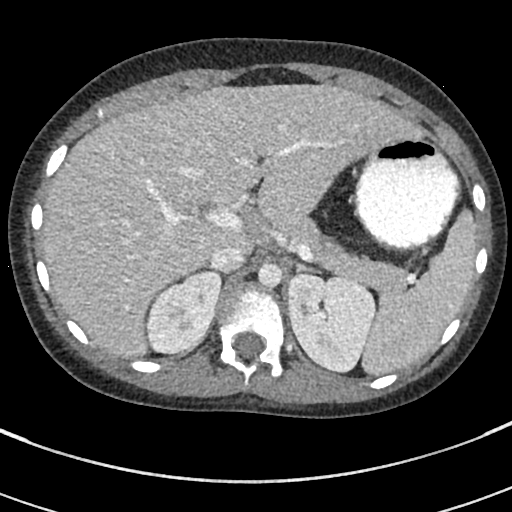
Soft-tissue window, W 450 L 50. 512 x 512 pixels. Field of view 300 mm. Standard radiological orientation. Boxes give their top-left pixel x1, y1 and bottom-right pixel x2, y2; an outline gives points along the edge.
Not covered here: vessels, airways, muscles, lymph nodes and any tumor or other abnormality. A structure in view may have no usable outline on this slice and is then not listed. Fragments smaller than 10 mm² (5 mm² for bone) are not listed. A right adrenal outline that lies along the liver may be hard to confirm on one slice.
Pediatric CT, axial slice, 7 y, boy, contrast given.
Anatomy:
- Liver: outline [304, 84, 338, 86, 369, 96, 410, 120, 424, 135, 388, 139, 345, 167, 317, 202, 282, 234, 277, 250, 253, 254, 230, 273, 208, 266, 199, 267, 159, 289, 149, 301, 144, 315, 143, 332, 148, 351, 144, 356, 126, 358, 100, 346, 58, 300, 43, 244, 46, 197, 68, 153, 96, 127, 144, 106, 223, 86]
- Right kidney: outline [201, 270, 212, 270, 221, 278, 216, 307, 207, 329, 198, 341, 183, 351, 173, 354, 155, 351, 146, 334, 146, 319, 151, 304, 165, 288, 178, 284, 187, 276]
- Vertebral canal: x1=233 y1=332 x2=265 y2=357
- Left kidney: outline [301, 273, 315, 275, 323, 281, 333, 276, 345, 278, 365, 288, 373, 298, 374, 314, 361, 353, 346, 372, 332, 371, 314, 362, 292, 329, 287, 307, 288, 284, 294, 275]
- Pancreas: outline [306, 216, 312, 218, 317, 226, 323, 248, 327, 252, 351, 254, 372, 262, 390, 262, 406, 272, 408, 278, 406, 287, 399, 293, 380, 297, 373, 287, 321, 268, 316, 263, 310, 247, 294, 239, 290, 234, 291, 229]
- Left adrenal: x1=295 y1=263 x2=321 y2=273
- Small bowel: x1=323 y1=234 x2=345 y2=253
- Stomach: outline [403, 138, 425, 139, 434, 144, 457, 173, 461, 192, 447, 223, 432, 242, 413, 251, 394, 252, 381, 247, 365, 233, 355, 213, 354, 195, 370, 154, 387, 142]
- Spleen: outline [463, 207, 467, 207, 473, 216, 475, 253, 471, 279, 455, 317, 438, 339, 411, 363, 390, 373, 367, 375, 362, 369, 361, 359, 378, 312, 378, 303, 406, 291, 428, 268, 429, 259, 444, 248, 448, 231]
- Bone: x1=32 y1=205 x2=41 y2=228; x1=37 y1=262 x2=49 y2=288; outline [62, 146, 65, 148, 65, 155, 58, 167, 51, 174, 48, 174, 46, 170, 48, 162, 52, 154]; x1=68 y1=322 x2=87 y2=342; x1=133 y1=361 x2=158 y2=372; outline [249, 292, 268, 296, 278, 309, 283, 339, 278, 351, 281, 371, 277, 375, 272, 373, 272, 366, 260, 358, 266, 347, 266, 340, 251, 329, 239, 331, 232, 337, 231, 342, 235, 359, 246, 367, 253, 366, 254, 369, 249, 375, 247, 376, 241, 370, 225, 362, 221, 357, 223, 344, 220, 331, 232, 321, 241, 307, 242, 297]; x1=372 y1=376 x2=394 y2=387; x1=442 y1=320 x2=458 y2=342; x1=473 y1=186 x2=484 y2=209; x1=476 y1=250 x2=486 y2=271
- Body surface (skin): outline [207, 38, 320, 40, 381, 52, 412, 67, 439, 87, 479, 137, 503, 194, 510, 222, 509, 254, 497, 300, 481, 336, 462, 363, 426, 394, 380, 413, 335, 419, 243, 411, 165, 409, 122, 401, 89, 388, 70, 375, 38, 340, 18, 295, 8, 247, 10, 197, 28, 148, 58, 109, 106, 69, 149, 50]